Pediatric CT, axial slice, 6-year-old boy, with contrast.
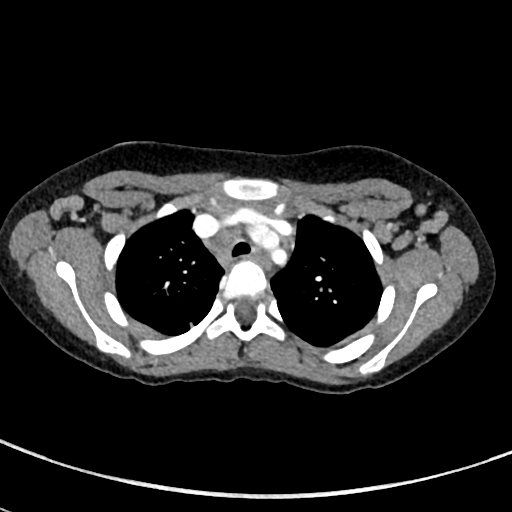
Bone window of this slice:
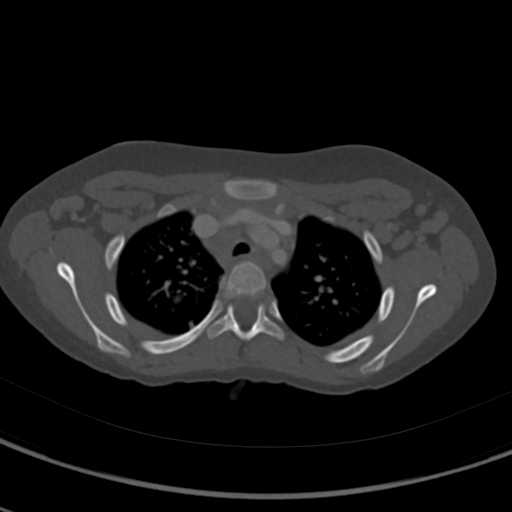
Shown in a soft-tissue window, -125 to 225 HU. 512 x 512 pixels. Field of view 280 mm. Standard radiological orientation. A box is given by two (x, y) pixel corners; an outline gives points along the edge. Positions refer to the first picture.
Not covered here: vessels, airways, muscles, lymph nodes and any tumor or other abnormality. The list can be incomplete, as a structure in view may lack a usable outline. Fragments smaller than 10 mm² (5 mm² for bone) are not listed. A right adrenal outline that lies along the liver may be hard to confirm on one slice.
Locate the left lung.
Outline (306, 214) (315, 214) (355, 232) (373, 259) (382, 284) (373, 318) (359, 331) (329, 347) (311, 345) (289, 330) (270, 286) (272, 276) (288, 262) (294, 247) (297, 222); area 31.3 cm².
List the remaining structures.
- Right lung: outline (178, 212) (191, 215) (189, 229) (222, 273) (217, 278) (217, 290) (209, 310) (203, 317) (196, 323) (190, 320) (186, 331) (166, 333) (137, 319) (126, 309) (118, 295) (116, 277) (118, 261) (128, 241) (146, 226) with a hole (167, 279) (172, 281) (168, 288) (170, 295) (168, 297) (161, 290) (153, 296) (151, 294); area 26.0 cm²
- Vertebral canal: outline (244, 299) (251, 302) (255, 308) (255, 319) (248, 325) (241, 324) (236, 319) (235, 316) (236, 304)
- Esophagus: (255, 256)-(271, 271)
- Bone: outline (61, 261) (69, 264) (74, 272) (77, 294) (89, 318) (105, 334) (120, 343) (129, 352) (129, 356) (115, 352) (104, 351) (98, 347) (94, 331) (84, 317) (74, 298) (74, 295) (69, 284) (59, 276) (56, 271) (56, 266); outline (122, 234) (124, 237) (123, 246) (112, 266) (109, 269) (106, 266) (104, 257) (106, 248) (113, 238); outline (106, 293) (110, 293) (115, 297) (127, 322) (126, 325) (121, 325) (117, 323) (111, 317) (105, 303) (104, 297); outline (217, 299) (221, 303) (222, 308) (208, 324) (209, 326) (221, 318) (227, 312) (227, 307) (231, 304) (233, 315) (239, 328) (243, 332) (247, 332) (257, 318) (258, 306) (262, 304) (265, 315) (280, 328) (283, 338) (279, 339) (267, 333) (260, 332) (248, 340) (242, 339) (230, 329) (210, 338) (208, 336) (207, 326) (193, 341) (169, 353) (153, 354) (142, 347) (141, 343) (144, 340) (164, 340) (189, 331) (205, 318); (158, 204)-(175, 216); outline (231, 180) (269, 182) (276, 186) (275, 194) (261, 199) (244, 199) (234, 197) (228, 194) (224, 189) (225, 182); outline (247, 261) (252, 262) (260, 268) (265, 279) (265, 286) (263, 289) (256, 292) (253, 295) (249, 293) (242, 293) (230, 297) (226, 296) (225, 284) (228, 280) (228, 277) (232, 269) (237, 264); (269, 300)-(281, 319); outline (367, 335) (372, 335) (373, 340) (369, 347) (357, 357) (338, 363) (330, 362) (325, 359) (325, 356) (330, 352) (341, 349); outline (428, 283) (432, 283) (436, 286) (436, 292) (432, 296) (424, 300) (418, 306) (406, 330) (385, 356) (383, 365) (378, 370) (367, 371) (363, 373) (360, 370) (360, 368) (391, 343) (404, 328) (414, 309) (418, 291) (422, 286); outline (366, 230) (373, 235) (379, 245) (382, 254) (382, 260) (380, 263) (373, 257) (364, 241) (363, 234); outline (388, 286) (391, 286) (394, 290) (394, 300) (392, 308) (387, 317) (383, 321) (379, 322) (378, 310) (383, 292)
- Body surface (skin): outline (134, 141) (276, 154) (364, 145) (402, 156) (450, 185) (474, 214) (493, 256) (495, 279) (489, 301) (465, 333) (416, 370) (387, 385) (349, 393) (321, 393) (282, 383) (258, 381) (150, 385) (95, 369) (54, 345) (1, 293) (1, 218) (21, 196) (52, 174) (100, 150)